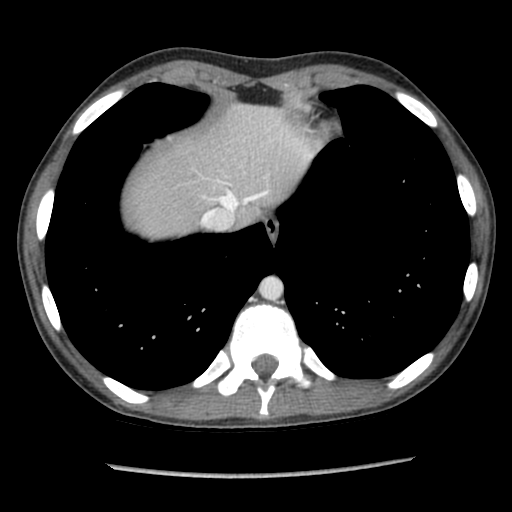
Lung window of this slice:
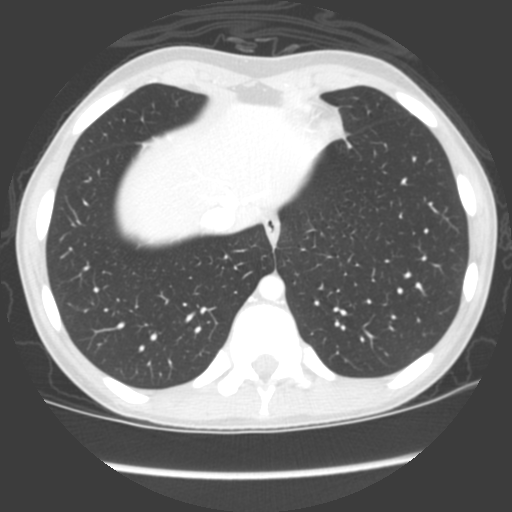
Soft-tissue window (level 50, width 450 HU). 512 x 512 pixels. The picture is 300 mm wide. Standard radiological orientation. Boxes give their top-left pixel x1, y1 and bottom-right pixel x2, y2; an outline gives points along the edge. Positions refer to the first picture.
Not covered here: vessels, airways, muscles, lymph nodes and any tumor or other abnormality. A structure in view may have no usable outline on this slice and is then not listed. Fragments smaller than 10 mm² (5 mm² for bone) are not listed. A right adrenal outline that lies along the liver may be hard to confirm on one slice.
Transverse CT slice, 14 y, male.
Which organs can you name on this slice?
Right lung, liver, spinal canal, esophagus and left lung.
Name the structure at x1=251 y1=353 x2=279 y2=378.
Spinal canal.
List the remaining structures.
Right lung: outline [156, 82, 204, 94, 207, 102, 191, 123, 141, 144, 117, 193, 116, 211, 121, 230, 143, 244, 158, 245, 199, 234, 232, 234, 261, 224, 273, 250, 273, 270, 259, 280, 235, 315, 225, 342, 196, 377, 163, 389, 141, 389, 100, 370, 72, 342, 48, 281, 46, 236, 58, 181, 79, 136, 137, 88]; 128.0 cm²
Liver: outline [234, 103, 282, 109, 315, 143, 316, 154, 301, 179, 279, 204, 237, 230, 232, 230, 224, 220, 214, 219, 188, 234, 144, 237, 135, 227, 130, 211, 132, 191, 141, 173, 154, 158, 180, 140, 210, 126]; 56.8 cm²
Esophagus: x1=265 y1=216 x2=277 y2=236
Left lung: outline [352, 86, 370, 86, 380, 90, 433, 133, 451, 166, 459, 200, 467, 217, 469, 236, 469, 257, 461, 285, 461, 299, 451, 324, 428, 351, 402, 369, 381, 377, 346, 377, 323, 363, 313, 347, 300, 336, 286, 302, 286, 287, 274, 269, 274, 249, 280, 234, 278, 210, 297, 193, 326, 146, 334, 140, 346, 138, 338, 109, 322, 99, 321, 94]; 140.0 cm²
Bones: x1=36 y1=191 x2=53 y2=238; outline [44, 287, 48, 289, 55, 304, 59, 317, 58, 329, 55, 328, 51, 323, 43, 305, 42, 291]; outline [117, 91, 120, 91, 121, 95, 114, 103, 84, 128, 77, 132, 74, 131, 74, 126, 78, 119, 92, 104, 104, 96]; outline [105, 378, 111, 378, 131, 390, 145, 396, 147, 399, 141, 403, 128, 402, 115, 394, 105, 384]; outline [221, 351, 223, 351, 227, 356, 229, 360, 229, 367, 210, 382, 202, 386, 196, 387, 194, 385, 195, 380, 207, 370]; outline [264, 304, 283, 310, 291, 319, 301, 350, 299, 362, 301, 379, 309, 383, 305, 386, 301, 380, 293, 376, 273, 378, 272, 375, 279, 362, 275, 356, 261, 353, 250, 364, 257, 374, 257, 379, 244, 378, 235, 392, 224, 395, 218, 390, 218, 384, 234, 367, 230, 344, 236, 322, 241, 313, 248, 308]; x1=258 y1=385 x2=274 y2=414; outline [307, 348, 310, 348, 312, 350, 318, 360, 333, 375, 331, 379, 326, 379, 319, 375, 305, 363, 304, 350]; outline [426, 354, 431, 354, 432, 358, 429, 365, 421, 373, 400, 387, 393, 388, 389, 386, 389, 384, 406, 368]; outline [399, 93, 405, 94, 413, 98, 427, 108, 435, 118, 435, 125, 430, 125, 426, 123, 408, 109, 398, 99, 397, 95]; x1=458 y1=176 x2=475 y2=214; x1=464 y1=264 x2=477 y2=299
Skin surface: outline [173, 47, 203, 48, 262, 58, 318, 51, 351, 52, 375, 58, 398, 70, 418, 87, 466, 143, 485, 175, 493, 199, 495, 247, 491, 276, 483, 307, 463, 348, 445, 371, 415, 396, 385, 411, 326, 423, 264, 429, 180, 427, 135, 419, 112, 411, 76, 384, 51, 355, 34, 323, 18, 262, 18, 219, 26, 188, 63, 125, 102, 81, 140, 56]